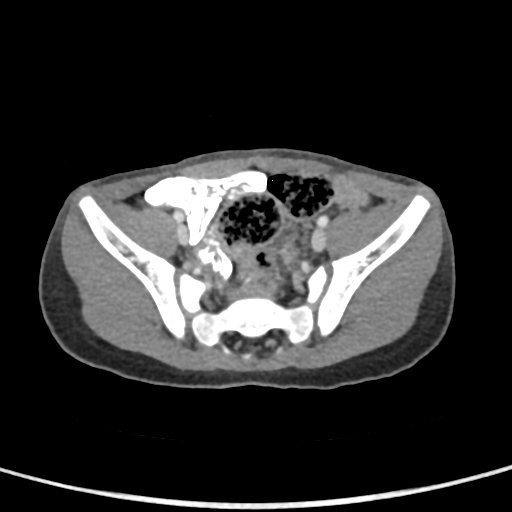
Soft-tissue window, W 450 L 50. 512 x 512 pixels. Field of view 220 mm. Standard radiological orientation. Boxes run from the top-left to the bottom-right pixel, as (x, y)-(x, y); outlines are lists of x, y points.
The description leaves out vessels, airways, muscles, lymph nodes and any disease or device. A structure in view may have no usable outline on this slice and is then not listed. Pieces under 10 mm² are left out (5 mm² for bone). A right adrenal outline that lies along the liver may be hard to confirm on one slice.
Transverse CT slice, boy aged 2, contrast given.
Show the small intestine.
Outline (243, 170) (263, 172) (266, 177) (265, 187) (261, 191) (246, 192) (226, 200) (215, 214) (212, 224) (215, 240) (232, 265) (231, 275) (225, 280) (208, 263) (204, 265) (194, 253) (188, 240) (185, 211) (176, 206) (150, 204) (144, 195) (149, 187) (169, 176) (214, 179); 9.3 cm².
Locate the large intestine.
Outline (278, 172) (335, 174) (362, 189) (370, 199) (359, 206) (332, 205) (306, 220) (286, 218) (282, 231) (273, 241) (251, 250) (237, 261) (231, 259) (217, 240) (214, 222) (219, 210) (229, 200) (262, 192) (269, 176); 12.8 cm².
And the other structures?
- Rectum: (226, 247)-(280, 301); 3.3 cm²
- Bones: outline (86, 196) (91, 197) (113, 224) (133, 242) (173, 266) (175, 298) (185, 323) (181, 337) (176, 336) (167, 327) (151, 294) (140, 279) (114, 257) (94, 235) (79, 205) (82, 198); (179, 274)-(206, 312); outline (248, 298) (268, 299) (285, 310) (307, 306) (312, 315) (312, 326) (307, 337) (293, 342) (286, 329) (273, 327) (255, 336) (245, 335) (237, 330) (224, 330) (218, 334) (218, 340) (212, 345) (200, 341) (192, 327) (192, 321) (197, 315) (202, 313) (217, 315) (234, 302); (308, 266)-(326, 303); outline (417, 195) (427, 200) (429, 207) (412, 234) (362, 280) (349, 299) (337, 324) (330, 332) (322, 334) (318, 325) (318, 311) (331, 282) (332, 262) (359, 251) (380, 236)
- Skin surface: outline (252, 148) (286, 148) (325, 154) (412, 178) (436, 195) (451, 233) (455, 262) (453, 310) (439, 343) (419, 361) (398, 373) (325, 389) (261, 386) (206, 389) (158, 385) (99, 369) (65, 351) (50, 332) (42, 313) (39, 272) (48, 236) (69, 195) (81, 185) (111, 174) (214, 151)